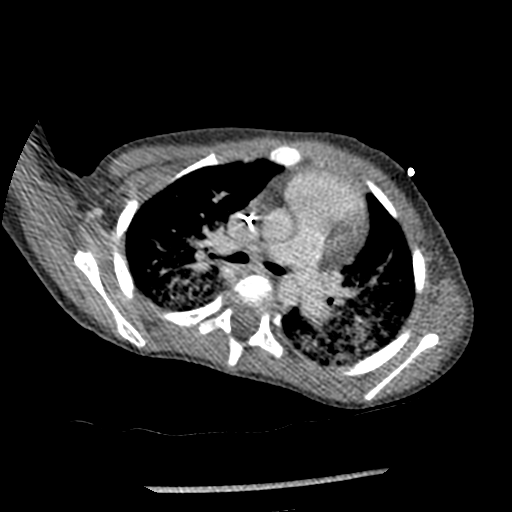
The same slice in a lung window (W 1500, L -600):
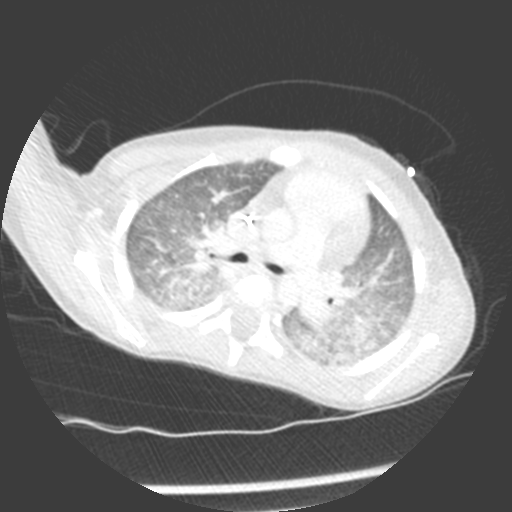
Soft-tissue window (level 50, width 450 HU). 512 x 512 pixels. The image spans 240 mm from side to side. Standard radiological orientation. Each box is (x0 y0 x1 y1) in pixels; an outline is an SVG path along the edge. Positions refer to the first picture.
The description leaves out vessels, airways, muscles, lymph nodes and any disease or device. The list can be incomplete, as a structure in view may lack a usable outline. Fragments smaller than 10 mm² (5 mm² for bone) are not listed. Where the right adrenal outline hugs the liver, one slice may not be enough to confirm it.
Axial CT image, 2 y, female, with intravenous and oral contrast.
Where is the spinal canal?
Outline M247 306L255 308L257 310L259 315L258 327L253 334L247 337H239L232 331L231 318L236 310Z.
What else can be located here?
- Right lung: outline M260 156L281 165V177L269 191L234 214L213 239L220 254L242 251L248 260L245 263L227 262L222 268V289L207 303L192 309H163L140 295L134 286L123 249L124 234L140 204L159 188L193 170L235 158Z
- Esophagus: outline M242 265L262 266L268 270L270 276L266 277L259 271H252L241 280L235 283L230 282L226 277V271L234 266Z
- Left lung: outline M369 195L377 199L405 232L412 256L415 302L405 324L387 344L361 358L321 365L293 347L282 332L281 320L288 310L296 307L310 321L320 324L344 301L348 291L342 284L340 271L364 237L366 198Z
- Bones: outline M78 251L84 253L90 252L94 256L99 272L101 285L107 298L121 316L136 330L144 340L145 342L142 346H138L120 334L116 319L106 301L92 285L87 276L75 264L74 257Z; (113 200 137 238); outline M115 253H117L124 261L131 278V297L127 299L120 288L116 276L114 268Z; outline M219 296L221 297V304L219 308L215 312L207 315L195 324L181 326L167 317V315L170 313L186 312L202 308L213 302Z; outline M212 153L217 160L216 163L202 165L179 176H176L189 166L207 157Z; (199 322 211 334); (215 309 231 332); (228 340 241 365); outline M251 275L263 276L267 279L271 288L266 292V295H261V298L256 301L246 298L235 289L237 283Z; outline M265 314L269 316V330L273 338L282 348V352L279 357L263 349L259 345H252L249 342L250 338L258 330L261 318Z; (271 146 300 165); outline M403 334L407 336V339L396 353L387 361L378 367L364 373H348L366 358L378 352Z; outline M430 333L435 334L438 337V342L432 347L426 348L415 357H413L407 365L404 366L370 399H367L365 396L394 370L398 368L418 346L422 338Z; outline M368 182L372 183L383 193L395 209L396 215H393L377 198L370 189L367 183Z; (413 250 425 289)
- Skin surface: outline M210 127L342 134L381 151L408 171L455 253L472 301L473 322L469 339L459 358L444 374L423 389L387 405L363 410L344 409L201 365L134 353L88 330L60 306L1 225V211L28 143L35 137L42 138L61 163L81 172L91 169L112 151L134 140Z